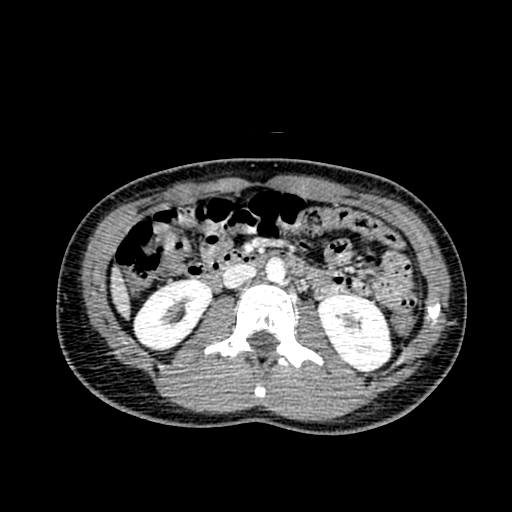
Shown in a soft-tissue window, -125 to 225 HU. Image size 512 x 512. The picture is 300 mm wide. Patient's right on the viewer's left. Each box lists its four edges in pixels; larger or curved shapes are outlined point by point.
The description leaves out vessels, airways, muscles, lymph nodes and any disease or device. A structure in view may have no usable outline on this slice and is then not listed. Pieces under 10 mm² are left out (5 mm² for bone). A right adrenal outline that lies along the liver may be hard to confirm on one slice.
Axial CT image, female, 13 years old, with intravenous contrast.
Structures:
[{"structure": "liver", "location": ["outline (114, 264) (117, 266) (120, 272) (127, 293) (129, 303) (128, 319) (126, 319) (119, 312) (113, 302) (111, 291) (111, 276)"]},
{"structure": "large intestine", "location": ["outline (141, 219) (147, 219) (151, 222) (153, 241) (163, 247) (163, 255) (160, 273) (155, 283) (141, 297) (131, 299) (122, 272) (114, 261) (113, 254) (127, 230)", "outline (268, 189) (297, 194) (314, 206) (349, 207) (377, 216) (404, 238) (409, 249) (406, 252) (384, 244) (363, 241) (358, 233) (348, 229) (339, 229) (316, 237) (273, 238) (258, 235) (256, 225) (260, 218) (252, 214) (247, 202) (256, 192)", "outline (412, 312) (414, 314) (414, 324) (410, 334) (406, 338) (399, 337) (394, 332) (392, 327) (392, 314) (396, 313) (406, 315)"]},
{"structure": "right kidney", "location": ["outline (179, 280) (197, 280) (205, 284) (211, 292) (209, 303) (192, 330) (178, 344) (168, 349) (151, 349) (136, 337) (133, 329) (134, 318) (144, 302) (156, 290)"]},
{"structure": "small intestine", "location": ["outline (217, 194) (234, 198) (257, 218) (255, 232) (237, 233) (233, 246) (216, 256) (198, 278) (181, 274) (163, 277) (161, 274) (165, 249) (155, 240) (154, 223) (150, 214) with a hole (193, 226) (198, 227) (205, 235) (200, 241) (203, 260) (200, 263) (185, 264) (182, 258) (191, 255) (191, 246) (185, 236) (177, 233) (177, 228)", "outline (337, 238) (406, 254) (413, 266) (417, 285) (418, 301) (415, 307) (407, 313) (400, 313) (382, 306) (372, 297) (348, 292) (327, 295) (317, 301) (307, 277) (288, 273) (286, 256) (291, 252) (308, 267) (327, 270) (324, 250)", "left=293, top=238, right=320, bottom=252"]},
{"structure": "duodenum", "location": ["outline (234, 249) (245, 255) (256, 254) (259, 256) (263, 256) (275, 250) (283, 250) (286, 254) (283, 258) (276, 256) (269, 257) (266, 260) (264, 267) (261, 271) (249, 262) (235, 261) (231, 263) (222, 272) (221, 291) (219, 293) (215, 293) (203, 281) (202, 276) (205, 270) (218, 257)"]},
{"structure": "left kidney", "location": ["outline (335, 295) (352, 295) (366, 299) (383, 314) (391, 341) (391, 355) (380, 367) (370, 371) (356, 369) (345, 361) (332, 345) (318, 315) (318, 305) (326, 298)"]},
{"structure": "bones", "location": ["outline (261, 284) (278, 287) (289, 296) (294, 315) (298, 316) (294, 325) (294, 337) (300, 345) (321, 358) (323, 362) (320, 365) (305, 359) (299, 367) (296, 367) (284, 355) (278, 353) (277, 347) (280, 341) (275, 333) (266, 328) (255, 329) (248, 334) (245, 339) (250, 348) (241, 350) (234, 356) (224, 356) (219, 351) (207, 354) (204, 352) (208, 346) (227, 339) (233, 333) (242, 295)", "left=255, top=386, right=265, bottom=396", "left=428, top=304, right=439, bottom=321"]},
{"structure": "skin surface", "location": ["outline (218, 158) (299, 158) (372, 172) (404, 186) (441, 221) (457, 249) (465, 275) (465, 334) (459, 354) (445, 378) (412, 411) (380, 427) (349, 428) (339, 434) (320, 434) (310, 428) (282, 428) (259, 422) (225, 427) (177, 427) (147, 421) (115, 409) (93, 395) (76, 378) (64, 359) (56, 333) (56, 285) (64, 251) (79, 222) (100, 199) (131, 180) (165, 168)"]}]